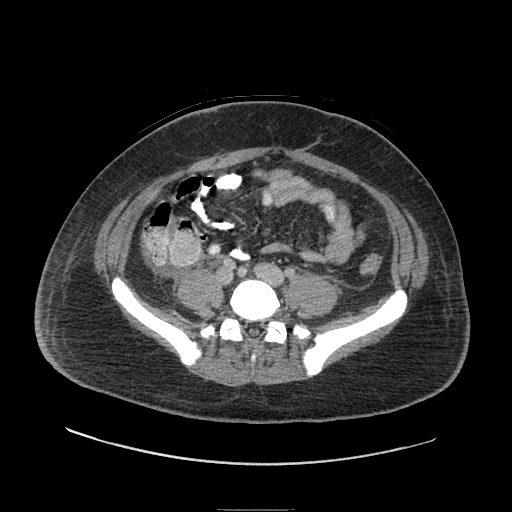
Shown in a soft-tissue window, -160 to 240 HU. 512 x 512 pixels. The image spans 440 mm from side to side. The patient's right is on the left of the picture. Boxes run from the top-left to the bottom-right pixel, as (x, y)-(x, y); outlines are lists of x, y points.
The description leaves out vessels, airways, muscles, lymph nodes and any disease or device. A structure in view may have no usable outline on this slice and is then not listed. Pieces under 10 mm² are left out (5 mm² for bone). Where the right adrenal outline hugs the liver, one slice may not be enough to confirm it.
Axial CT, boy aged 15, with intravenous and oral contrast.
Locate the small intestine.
Outline (214, 170) (231, 170) (237, 171) (240, 174) (242, 183) (239, 187) (220, 192) (213, 199) (203, 202) (203, 207) (211, 218) (215, 220) (230, 220) (235, 223) (235, 227) (229, 230) (207, 228) (188, 205) (190, 195) (176, 203) (172, 199) (172, 192) (178, 180) (194, 173); outline (216, 241) (219, 243) (222, 251) (225, 253) (229, 252) (233, 247) (237, 247) (245, 250) (251, 257) (249, 259) (241, 261) (232, 257) (218, 259) (214, 256) (207, 256) (205, 253) (206, 246) (209, 243); outline (258, 167) (290, 169) (296, 176) (306, 178) (317, 188) (330, 189) (349, 206) (351, 227) (355, 230) (359, 223) (365, 225) (366, 238) (363, 244) (340, 265) (308, 262) (289, 252) (261, 253) (262, 247) (281, 242) (298, 253) (312, 250) (322, 254) (328, 240) (328, 222) (318, 206) (301, 200) (278, 207) (266, 207) (262, 203) (263, 182) (252, 175) (252, 170).
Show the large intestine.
Outline (160, 198) (170, 201) (174, 206) (173, 214) (188, 218) (206, 237) (199, 260) (192, 267) (177, 267) (166, 263) (162, 268) (156, 269) (146, 255) (142, 227) (146, 216); (359, 252)-(383, 276).
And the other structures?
- Bones: outline (116, 278) (123, 282) (135, 299) (146, 310) (181, 330) (192, 342) (195, 343) (200, 354) (193, 363) (185, 364) (178, 351) (164, 337) (142, 323) (116, 299) (112, 291) (112, 283); (200, 326)-(213, 337); (220, 319)-(242, 340); (230, 280)-(279, 320); (265, 321)-(286, 343); (294, 326)-(309, 338); outline (398, 290) (401, 290) (406, 296) (405, 308) (400, 316) (335, 349) (325, 359) (321, 369) (317, 373) (310, 375) (307, 372) (304, 356) (316, 344) (315, 338) (318, 335) (357, 323) (369, 317)
- Skin surface: outline (253, 99) (300, 102) (370, 125) (416, 166) (434, 190) (455, 234) (469, 309) (469, 343) (465, 359) (456, 377) (442, 391) (408, 407) (368, 417) (317, 423) (296, 420) (289, 423) (228, 423) (166, 413) (88, 389) (62, 375) (42, 354) (34, 330) (34, 306) (40, 277) (64, 220) (86, 187) (130, 144) (160, 124) (197, 108)